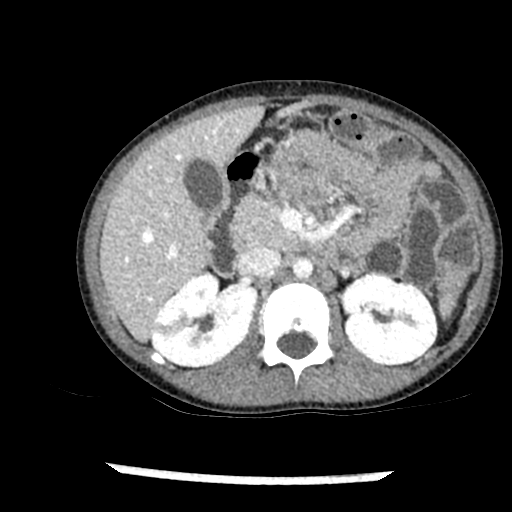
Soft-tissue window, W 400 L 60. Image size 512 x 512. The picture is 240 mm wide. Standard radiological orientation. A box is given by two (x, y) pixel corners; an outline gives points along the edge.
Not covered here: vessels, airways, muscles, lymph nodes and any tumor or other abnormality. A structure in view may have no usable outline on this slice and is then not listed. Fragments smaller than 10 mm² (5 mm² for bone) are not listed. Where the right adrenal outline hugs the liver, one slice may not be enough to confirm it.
Pediatric CT, axial slice, male, 6 years old, with intravenous contrast.
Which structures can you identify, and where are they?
Liver: outline (252, 105) (263, 106) (261, 116) (222, 166) (206, 156) (195, 154) (181, 167) (183, 193) (204, 220) (206, 265) (164, 301) (155, 314) (148, 340) (140, 342) (129, 333) (114, 310) (100, 272) (102, 229) (116, 189) (133, 162) (165, 134) (198, 118); (278, 101)-(307, 116)
Right kidney: outline (203, 272) (218, 279) (219, 292) (231, 284) (247, 284) (255, 288) (257, 300) (247, 333) (235, 348) (209, 365) (183, 366) (156, 351) (152, 333) (159, 310) (188, 281)
Gallbladder: (181, 156)-(226, 214)
Duodenum: outline (246, 149) (258, 152) (263, 157) (263, 162) (251, 189) (241, 201) (233, 219) (231, 238) (239, 255) (235, 273) (226, 278) (217, 274) (208, 264) (205, 217) (219, 211) (226, 200) (227, 179) (224, 166) (234, 153)
Pancreas: outline (250, 193) (254, 193) (275, 205) (280, 226) (301, 238) (302, 244) (298, 249) (283, 251) (263, 245) (253, 245) (239, 249) (236, 246) (233, 239) (234, 222) (239, 209)
Small intestine: outline (304, 128) (317, 128) (343, 146) (385, 166) (400, 166) (420, 158) (437, 162) (444, 177) (460, 188) (469, 210) (443, 233) (435, 251) (441, 270) (429, 289) (380, 271) (355, 274) (342, 266) (323, 267) (315, 263) (308, 252) (308, 245) (333, 237) (343, 222) (365, 210) (357, 203) (349, 203) (320, 221) (312, 213) (280, 204) (274, 199) (268, 176) (272, 154) (285, 136)
Spinal canal: (277, 331)-(317, 359)
Large intestine: outline (339, 108) (354, 110) (396, 130) (410, 134) (421, 145) (420, 155) (405, 163) (386, 165) (350, 145) (339, 142) (328, 135) (322, 126) (322, 117) (327, 112); outline (465, 216) (470, 217) (475, 226) (480, 250) (479, 268) (462, 289) (436, 293) (434, 286) (443, 269) (437, 258) (437, 250) (446, 232)
Left kidney: outline (371, 272) (415, 286) (433, 312) (435, 339) (409, 362) (395, 365) (375, 363) (358, 351) (346, 334) (345, 324) (349, 316) (343, 310) (341, 294) (351, 282)
Spleen: (438, 292)-(459, 319)
Skeleton: (152, 353)-(162, 362); outline (294, 283) (311, 286) (323, 296) (329, 311) (327, 332) (331, 351) (326, 360) (306, 366) (297, 376) (286, 363) (278, 362) (270, 365) (265, 361) (262, 356) (265, 338) (261, 331) (261, 320) (272, 294) with a hole (291, 331) (305, 332) (315, 342) (312, 350) (301, 358) (292, 358) (277, 344) (284, 334)
Outer skin contour: outline (280, 79) (348, 84) (409, 108) (437, 127) (463, 152) (481, 177) (493, 203) (501, 234) (502, 266) (491, 316) (460, 361) (433, 383) (400, 401) (367, 409) (280, 411) (254, 416) (229, 415) (189, 405) (154, 388) (122, 363) (99, 336) (84, 306) (76, 266) (79, 225) (96, 182) (116, 154) (153, 122) (195, 98) (234, 84)